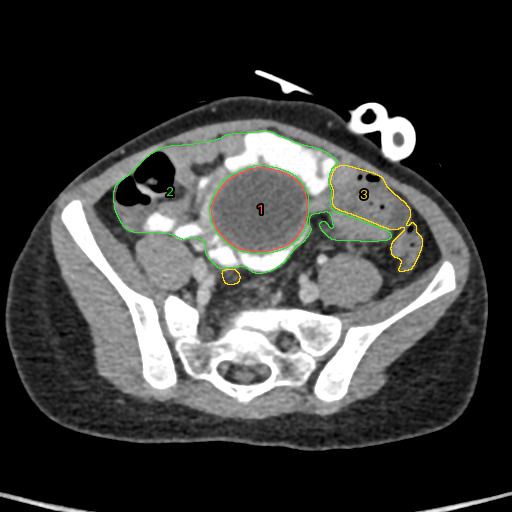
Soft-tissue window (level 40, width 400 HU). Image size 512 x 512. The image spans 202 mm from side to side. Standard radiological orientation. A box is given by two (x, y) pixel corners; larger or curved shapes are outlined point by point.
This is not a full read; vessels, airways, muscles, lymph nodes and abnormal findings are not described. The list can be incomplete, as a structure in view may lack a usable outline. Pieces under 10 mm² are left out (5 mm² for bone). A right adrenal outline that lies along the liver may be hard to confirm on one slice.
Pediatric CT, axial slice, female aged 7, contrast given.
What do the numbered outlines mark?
1: bladder
2: small bowel
3: large bowel
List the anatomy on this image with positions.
- Small bowel: outline (259, 130) (321, 149) (334, 157) (337, 163) (328, 179) (331, 207) (387, 230) (391, 237) (378, 241) (331, 239) (319, 226) (321, 221) (331, 228) (333, 226) (330, 214) (326, 211) (314, 213) (309, 218) (311, 230) (308, 236) (286, 260) (270, 271) (255, 273) (245, 266) (217, 267) (206, 255) (204, 242) (198, 238) (133, 232) (122, 225) (114, 209) (114, 187) (150, 153) (165, 146) (204, 142) (226, 134) with a hole (254, 165) (276, 167) (291, 173) (308, 194) (308, 215) (302, 233) (288, 246) (267, 253) (244, 252) (228, 244) (214, 229) (209, 212) (210, 202) (221, 183) (230, 175)
- Large bowel: (221, 269)-(240, 284); outline (339, 165) (352, 166) (381, 176) (386, 185) (409, 207) (410, 217) (406, 224) (413, 222) (422, 238) (421, 250) (411, 269) (399, 271) (401, 261) (391, 254) (390, 249) (392, 241) (404, 229) (403, 227) (388, 229) (333, 206) (330, 179) (333, 170)
- Bladder: outline (256, 167) (289, 174) (300, 183) (306, 196) (305, 221) (298, 235) (288, 244) (266, 251) (249, 251) (229, 243) (217, 230) (211, 214) (212, 202) (221, 186) (236, 174)
- Bone: outline (74, 200) (81, 203) (93, 239) (112, 270) (127, 287) (152, 301) (173, 364) (175, 382) (172, 385) (159, 389) (144, 377) (135, 326) (125, 300) (77, 244) (62, 220) (65, 207); outline (170, 296) (197, 312) (195, 332) (212, 340) (233, 329) (244, 312) (267, 310) (297, 309) (330, 316) (340, 322) (340, 333) (325, 353) (312, 357) (314, 367) (305, 379) (272, 387) (248, 401) (240, 401) (209, 380) (186, 370) (166, 321) (164, 306) with a hole (278, 324) (296, 334) (303, 352) (282, 352) (265, 336) with a hole (223, 359) (245, 365) (264, 362) (272, 374) (261, 384) (234, 385) (215, 371); outline (445, 262) (448, 262) (453, 268) (454, 288) (413, 309) (384, 328) (366, 348) (351, 375) (346, 392) (339, 399) (326, 401) (318, 397) (315, 392) (318, 378) (343, 345) (350, 328) (378, 324) (407, 307) (425, 291)
- Body surface (skin): outline (228, 96) (298, 100) (329, 108) (347, 122) (353, 133) (365, 136) (377, 146) (385, 161) (418, 174) (441, 192) (459, 213) (477, 245) (485, 272) (487, 331) (473, 396) (452, 423) (403, 441) (337, 451) (292, 451) (240, 443) (130, 443) (73, 431) (47, 417) (32, 402) (1, 338) (0, 298) (34, 223) (69, 182) (115, 148) (189, 106)